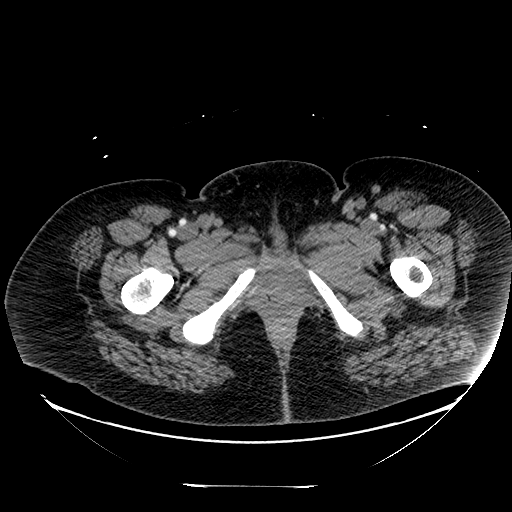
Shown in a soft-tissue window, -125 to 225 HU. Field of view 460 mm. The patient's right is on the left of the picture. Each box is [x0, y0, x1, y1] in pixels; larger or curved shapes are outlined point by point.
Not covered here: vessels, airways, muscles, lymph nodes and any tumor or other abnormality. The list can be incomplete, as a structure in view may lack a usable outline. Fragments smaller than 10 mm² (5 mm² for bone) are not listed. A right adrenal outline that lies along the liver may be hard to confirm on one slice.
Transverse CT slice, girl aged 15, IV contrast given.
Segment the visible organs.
Right proximal femur at [120, 268, 174, 314]. Left proximal femur: [389, 257, 431, 296]. Other bones: outline 248,269 254,270 252,279 219,317 214,327 212,338 205,343 195,343 187,339 183,333 184,324 192,317 197,316 218,302 237,280 239,275; outline 309,271 312,271 332,291 342,306 361,323 362,329 356,335 347,333 341,329 332,310 311,279. Skin surface: outline 375,156 416,158 451,168 485,190 510,222 511,287 502,325 489,361 468,387 417,397 341,421 219,429 170,423 128,411 100,399 79,385 29,366 21,357 5,307 9,277 43,224 76,195 114,182 162,178 177,182 192,197 197,197 194,195 218,175 247,164 296,160 315,164 337,178 356,161.